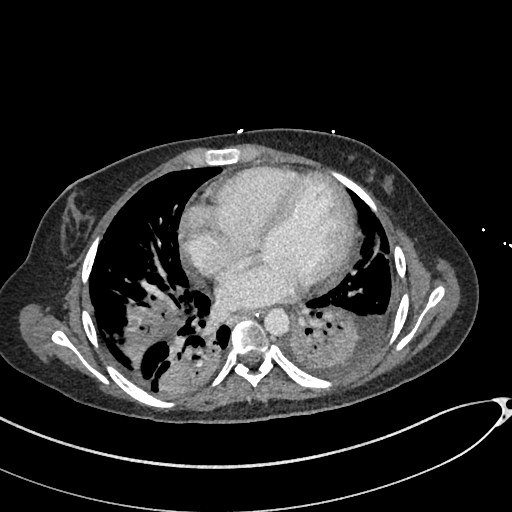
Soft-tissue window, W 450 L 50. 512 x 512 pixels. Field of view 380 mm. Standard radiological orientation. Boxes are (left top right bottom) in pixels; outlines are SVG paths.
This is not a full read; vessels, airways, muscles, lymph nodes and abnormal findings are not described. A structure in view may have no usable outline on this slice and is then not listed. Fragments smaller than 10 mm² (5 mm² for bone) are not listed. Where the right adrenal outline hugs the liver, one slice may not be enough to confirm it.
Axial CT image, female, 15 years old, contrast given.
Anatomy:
| Structure | Location |
|---|---|
| Spinal canal | (242 350 262 368) |
| Right lung | outline M213 167L219 172L191 194L176 229L179 262L187 279L186 286L169 282L155 253L153 263L165 287L140 279L138 283L145 294L140 300H127L124 305L126 322L121 333L104 331L102 335L90 297V274L98 246L112 220L149 182L170 172Z; outline M109 339L126 357L129 363L128 365L119 361L113 355L106 342Z; outline M160 342H163L166 345L167 354L157 364L151 375L145 377L142 372V361L144 356L149 348Z; outline M186 290L190 292L197 291L205 295L209 299V311L200 316L198 313V308L194 303L192 301L184 300L182 298Z; (217 326 229 346) |
| Left lung | outline M354 196L362 200L379 221L387 241V251H384L380 246L381 237L376 232L369 249L371 255L363 265L366 268L379 254L387 261L390 281L389 298L385 310L381 313H356L331 302L320 306L311 305L313 300L333 290L347 276H354L358 272L357 264L364 259L360 250L366 235L360 225L359 212L353 200Z with a hole M359 287L363 288L361 294L351 298L347 297L349 289Z |
| Heart | outline M248 163L287 164L318 170L336 179L349 196L358 225L357 253L347 274L327 292L282 305L230 308L218 304L188 279L179 249L180 222L186 204L214 176Z |
| Esophagus | (240 309 265 321) |
| Right breast | outline M76 189L77 193L75 197V203L77 207L83 212L89 210L94 212L96 219L80 248L72 255L63 256L60 253L58 245L59 226L64 205L69 196Z |
| Left breast | outline M348 150H358L364 152L386 168L397 181L396 193L394 195H388L363 178L342 155L341 153L343 151Z |
| Skeleton | outline M58 330L66 336L83 359L107 380V383H104L91 372L72 349L65 345L58 344L52 340L51 337L53 333Z; outline M96 239L97 246L93 262L87 279L83 281V263L88 251Z; outline M84 311L87 312L94 327L97 346L91 342L84 329L82 321V313Z; outline M108 367H112L128 381L152 397L162 402L173 404L169 407H158L141 402L132 397L114 381L108 371Z; (207 149 239 164); outline M246 320L258 324L268 338L269 344L277 346L282 355L298 369L330 384L327 387L303 386L295 381L272 357L270 360L271 368L253 386L235 370L240 363L248 369V374L254 376L261 373L259 368L265 356L258 355L250 349L244 353H237L235 355V362L222 380L213 385L233 349L232 332L234 328L238 323Z; outline M335 173L347 178L361 188L374 203L375 209L371 207L352 189L341 182L334 175Z; outline M404 295H407L408 299V308L405 320L396 337L390 342L394 330L395 317L400 302Z; (394 247 405 276); outline M440 286L444 290V293L440 300L425 312L421 318L417 329L407 343L400 349H397L396 347L399 342L415 326L418 318L428 303L431 293Z |
| Outer skin contour | outline M275 128L329 132L370 147L408 178L457 238L473 265L478 297L471 327L448 358L414 379L352 405L310 415L250 423H164L121 415L76 401L1 358V284L24 261L44 214L71 184L155 146Z |